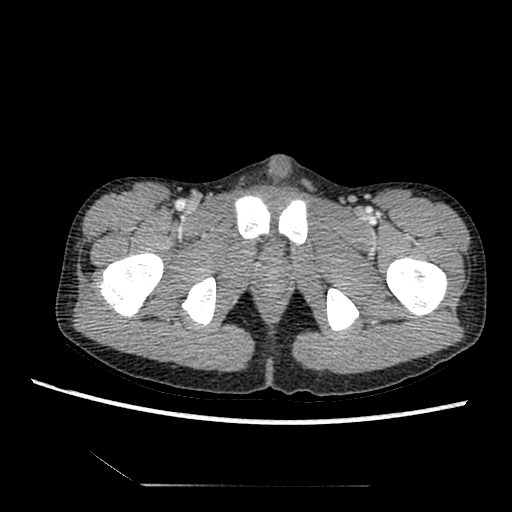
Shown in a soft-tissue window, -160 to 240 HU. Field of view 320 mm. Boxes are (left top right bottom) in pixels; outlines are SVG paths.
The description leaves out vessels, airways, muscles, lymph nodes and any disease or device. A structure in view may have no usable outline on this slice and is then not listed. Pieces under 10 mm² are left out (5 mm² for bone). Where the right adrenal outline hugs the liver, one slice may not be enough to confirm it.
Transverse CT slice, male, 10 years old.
Structures:
Right proximal femur at outline M146 252L154 254L162 260L161 276L133 314H122L115 310L105 299L101 288L102 274L111 263Z; about 10.7 cm² on this slice. Prostate at (255 256 287 281); about 2.8 cm² on this slice. Urinary bladder: (259 235 286 255); about 1.7 cm² on this slice. The rectum is at (259 282 286 304); about 1.8 cm² on this slice. Left proximal femur at outline M400 258L431 263L444 273L446 277L445 288L439 302L431 311L424 314L414 313L388 286L387 270L395 260Z; about 9.8 cm² on this slice. Other bones at (182 277 216 325); (235 196 270 238); (279 200 307 243); (326 288 358 330). Outer skin contour at outline M276 154L289 156L345 186L415 182L438 188L456 200L473 222L485 258L486 311L477 340L455 357L390 387L353 395L319 396L277 391L224 395L175 389L120 373L64 336L56 320V295L64 249L76 214L94 192L108 182L131 176L182 182L215 180Z.